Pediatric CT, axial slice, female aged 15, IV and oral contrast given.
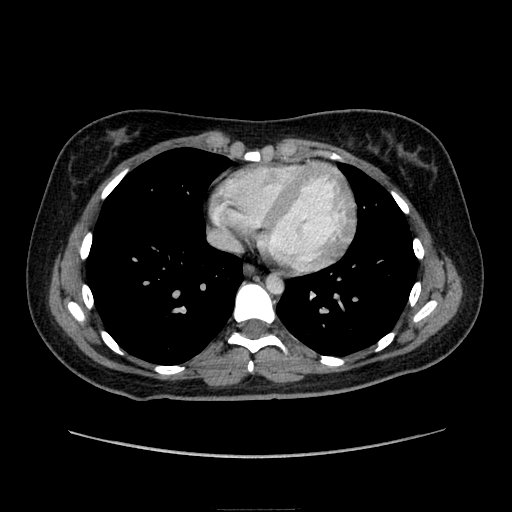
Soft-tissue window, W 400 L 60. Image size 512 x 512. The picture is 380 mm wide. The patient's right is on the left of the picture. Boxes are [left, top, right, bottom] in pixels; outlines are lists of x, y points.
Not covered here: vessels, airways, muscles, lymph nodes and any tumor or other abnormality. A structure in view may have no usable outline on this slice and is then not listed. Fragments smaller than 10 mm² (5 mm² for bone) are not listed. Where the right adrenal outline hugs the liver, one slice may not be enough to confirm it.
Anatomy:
The spinal canal is at [243, 319, 263, 338]. The right lung is at outline 175,148 195,148 230,160 229,165 208,185 201,213 205,223 205,241 212,248 238,258 243,278 235,290 231,313 215,336 190,358 165,365 133,355 108,332 88,284 87,262 104,201 134,169 with a hole 145,279 151,282 148,286 141,284 with a hole 202,282 206,285 203,292 199,289 with a hole 175,289 182,292 176,300 171,296 with a hole 177,305 184,305 187,311 171,314 169,311; 128.9 cm². The left lung is at outline 341,164 360,170 393,199 407,223 417,269 407,300 393,326 384,335 370,345 345,355 324,355 291,333 278,316 276,307 289,282 335,264 354,239 358,204 350,182 339,167 with a hole 311,289 317,294 310,302 307,298 with a hole 335,291 340,294 345,312 331,296 with a hole 322,305 330,310 327,314 317,310; 75.1 cm². Heart: outline 309,160 335,166 353,193 356,225 340,258 316,271 290,276 218,249 207,240 203,203 208,187 223,171 238,164 298,164; 79.2 cm². Esophagus at [259, 271, 266, 283]. The right breast is at outline 130,110 197,115 205,120 205,128 199,133 158,141 118,163 95,188 72,226 59,229 46,223 40,207 62,147 97,120; 43.9 cm². The left breast is at outline 338,110 396,114 429,132 441,144 453,167 467,211 466,225 450,233 438,231 376,165 337,145 313,140 307,129 310,117; 51.1 cm². Bones: [68, 302, 83, 320]; [80, 234, 91, 258]; [82, 285, 93, 307]; outline 125,170 126,172 117,184 107,195 102,197 102,192 104,188 115,177; outline 102,332 107,333 111,337 116,343 121,353 114,351 104,341 102,337; [156, 366, 183, 374]; outline 236,333 251,340 273,335 281,342 283,348 275,344 268,344 262,346 255,352 252,352 243,345 237,343 230,343 228,341 232,335; [234, 284, 274, 322]; [245, 152, 259, 161]; [248, 362, 253, 371]; [321, 356, 342, 366]; [376, 333, 393, 350]; [392, 192, 408, 212]; [409, 283, 420, 305]; [413, 239, 424, 258]; outline 431,301 435,301 436,303 434,308 427,315 415,321 414,317 416,314 427,303. The skin surface is at outline 354,108 393,112 423,125 441,142 455,169 481,252 483,290 472,327 448,355 419,371 342,393 289,399 189,401 138,400 112,393 79,377 48,348 34,325 28,306 28,249 54,163 63,146 77,131 104,116 126,110 162,110 236,120 279,120.